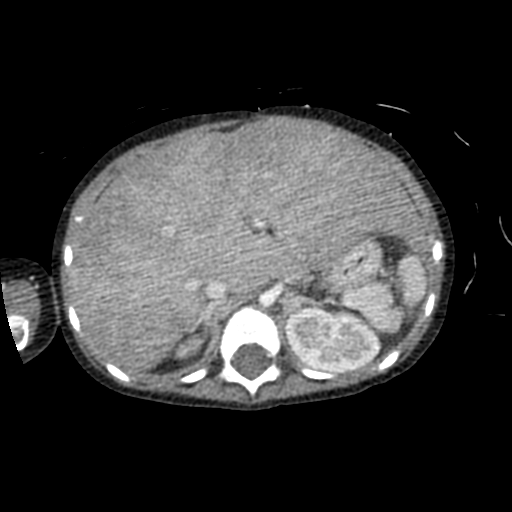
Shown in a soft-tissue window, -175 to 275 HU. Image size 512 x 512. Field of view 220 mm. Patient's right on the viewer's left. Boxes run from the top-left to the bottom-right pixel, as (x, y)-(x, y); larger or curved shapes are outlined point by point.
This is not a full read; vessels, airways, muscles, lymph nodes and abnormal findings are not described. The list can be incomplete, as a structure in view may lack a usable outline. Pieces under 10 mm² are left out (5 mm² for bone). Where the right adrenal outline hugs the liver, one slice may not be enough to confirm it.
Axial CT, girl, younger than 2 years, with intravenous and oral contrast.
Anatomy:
[{"structure": "liver", "location": ["outline (268, 118) (294, 119) (330, 128) (380, 155) (415, 206) (427, 240) (428, 263) (398, 237) (384, 232) (369, 233) (315, 273) (275, 279) (256, 289) (209, 298) (171, 348) (151, 368) (133, 371) (121, 367) (99, 348) (87, 332) (74, 296) (73, 255) (87, 212) (120, 172) (149, 152) (187, 136) (212, 131) (231, 132) (248, 122)"], "area": "about 95.5 cm² on this slice"},
{"structure": "right kidney", "location": ["outline (198, 333) (203, 338) (203, 343) (199, 351) (194, 356) (188, 359) (175, 360) (173, 358) (173, 353) (177, 345) (185, 338)"], "area": "about 1.0 cm² on this slice"},
{"structure": "right adrenal gland", "location": ["outline (218, 299) (223, 299) (225, 302) (217, 305) (210, 313) (207, 324) (208, 337) (205, 337) (202, 334) (201, 321) (199, 322) (193, 333) (187, 334) (207, 304) (211, 301)"]},
{"structure": "spinal canal", "location": ["outline (245, 344) (258, 345) (262, 347) (267, 354) (267, 366) (263, 372) (256, 376) (245, 376) (237, 371) (232, 364) (232, 359) (235, 351)"]},
{"structure": "left adrenal gland", "location": ["(280, 294)-(323, 317)"]},
{"structure": "left kidney", "location": ["outline (305, 307) (315, 307) (330, 313) (345, 309) (359, 316) (379, 339) (381, 347) (378, 353) (367, 363) (349, 371) (336, 373) (308, 367) (294, 354) (285, 335) (287, 319)"], "area": "about 8.9 cm² on this slice"},
{"structure": "stomach", "location": ["outline (372, 236) (378, 240) (382, 249) (383, 258) (378, 272) (371, 280) (355, 287) (334, 292) (323, 291) (316, 285) (317, 276) (326, 267) (354, 246)"], "area": "about 4.2 cm² on this slice"},
{"structure": "pancreas", "location": ["outline (376, 279) (383, 279) (388, 282) (395, 304) (404, 309) (403, 321) (399, 329) (394, 333) (378, 330) (358, 310) (346, 307) (339, 302) (339, 296) (343, 292) (368, 284)"], "area": "about 3.9 cm² on this slice"},
{"structure": "spleen", "location": ["outline (409, 254) (417, 254) (419, 256) (427, 277) (426, 292) (419, 303) (414, 307) (407, 307) (402, 303) (402, 289) (396, 274) (398, 262) (400, 259)"], "area": "about 2.4 cm² on this slice"},
{"structure": "skeleton", "location": ["outline (13, 314) (23, 316) (28, 321) (32, 331) (32, 334) (25, 344) (19, 349) (12, 334) (10, 323) (8, 320) (8, 317)", "(64, 246)-(72, 265)", "(69, 307)-(79, 330)", "(107, 364)-(128, 381)", "(182, 369)-(205, 382)", "outline (243, 308) (259, 311) (270, 318) (276, 327) (279, 340) (279, 347) (273, 355) (269, 354) (270, 352) (260, 344) (249, 342) (241, 344) (229, 360) (229, 364) (248, 380) (255, 379) (272, 365) (278, 370) (279, 372) (274, 379) (263, 381) (253, 393) (241, 383) (229, 381) (221, 375) (225, 367) (225, 360) (220, 348) (222, 336) (233, 315)", "(302, 368)-(332, 378)", "(379, 351)-(398, 369)", "(425, 294)-(434, 315)", "(432, 241)-(442, 261)"]},
{"structure": "outer skin contour", "location": ["outline (278, 104) (329, 108) (380, 128) (408, 152) (435, 190) (452, 231) (455, 271) (443, 322) (424, 353) (400, 374) (363, 391) (334, 399) (258, 410) (183, 406) (132, 397) (96, 380) (60, 344) (41, 350) (39, 355) (24, 364) (1, 305) (4, 301) (1, 260) (39, 260) (49, 252) (62, 210) (93, 164) (121, 140) (164, 120)"]}]